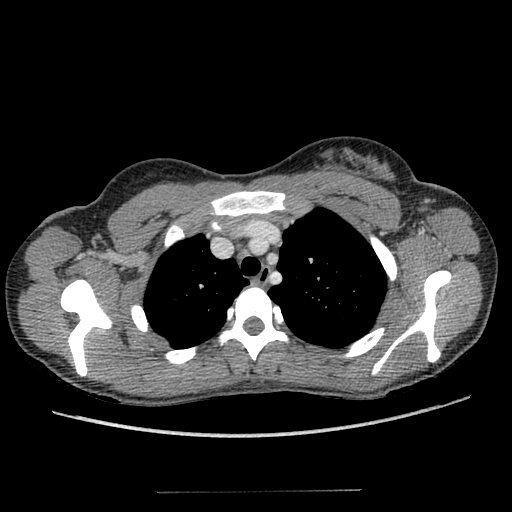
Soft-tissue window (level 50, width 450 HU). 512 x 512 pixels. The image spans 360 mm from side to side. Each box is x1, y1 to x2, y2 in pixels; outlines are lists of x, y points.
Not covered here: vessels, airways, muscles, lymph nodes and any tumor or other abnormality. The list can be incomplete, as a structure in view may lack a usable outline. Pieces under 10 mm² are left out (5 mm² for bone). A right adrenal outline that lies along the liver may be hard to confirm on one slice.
Axial CT image, female, 16 years old, IV and oral contrast given.
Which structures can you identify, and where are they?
- Spinal canal: x1=243 y1=316 x2=264 y2=335
- Right lung: outline [195, 237, 204, 240, 209, 254, 216, 260, 233, 261, 244, 282, 225, 308, 225, 317, 215, 332, 192, 345, 177, 347, 152, 326, 145, 308, 146, 295, 163, 255, 177, 244]
- Left lung: outline [317, 209, 331, 212, 350, 226, 370, 247, 385, 276, 385, 291, 371, 325, 360, 336, 338, 347, 314, 343, 296, 334, 286, 322, 282, 308, 269, 293, 283, 281, 278, 263, 284, 233]
- Esophagus: x1=257 y1=266 x2=269 y2=283
- Right breast: outline [152, 159, 179, 160, 204, 170, 215, 179, 189, 183, 161, 183, 120, 201, 103, 201, 100, 199, 100, 195, 105, 187, 122, 170, 138, 162]
- Left breast: outline [333, 137, 363, 138, 394, 151, 405, 161, 419, 183, 419, 202, 414, 207, 409, 207, 385, 186, 341, 170, 281, 170, 272, 167, 308, 144]
- Bones: outline [80, 279, 87, 282, 91, 287, 96, 301, 111, 323, 107, 329, 103, 330, 102, 328, 93, 326, 86, 334, 83, 343, 87, 368, 85, 375, 80, 375, 76, 371, 68, 344, 69, 335, 79, 323, 80, 317, 76, 312, 65, 310, 60, 303, 61, 295, 66, 287]; x1=131 y1=306 x2=147 y2=332; x1=165 y1=225 x2=183 y2=245; x1=166 y1=348 x2=194 y2=364; x1=211 y1=191 x2=285 y2=216; x1=212 y1=222 x2=218 y2=228; outline [252, 287, 263, 290, 271, 303, 271, 307, 276, 306, 279, 308, 282, 320, 278, 322, 273, 312, 271, 314, 271, 322, 275, 330, 283, 332, 286, 336, 285, 340, 274, 340, 265, 344, 255, 359, 251, 357, 240, 341, 231, 338, 223, 342, 220, 338, 226, 330, 230, 330, 233, 327, 236, 319, 235, 312, 228, 318, 228, 310, 230, 308, 234, 309, 241, 293]; outline [378, 328, 382, 328, 383, 332, 375, 345, 359, 355, 347, 355, 351, 350, 352, 346, 357, 341]; outline [373, 238, 377, 239, 392, 255, 396, 266, 396, 274, 394, 279, 391, 279, 374, 250, 371, 243]; outline [440, 270, 449, 272, 451, 274, 451, 278, 446, 284, 437, 290, 435, 297, 437, 312, 433, 337, 434, 343, 440, 352, 439, 357, 434, 361, 428, 360, 427, 338, 423, 331, 418, 330, 400, 341, 390, 352, 379, 370, 373, 374, 372, 370, 374, 365, 391, 345, 420, 318, 425, 307, 423, 284, 428, 276]
- Skin surface: outline [338, 136, 367, 138, 392, 149, 420, 179, 462, 197, 478, 214, 493, 240, 497, 277, 487, 322, 472, 348, 445, 371, 374, 399, 339, 399, 281, 392, 218, 397, 173, 405, 130, 405, 74, 389, 29, 356, 17, 342, 4, 299, 6, 274, 19, 247, 50, 215, 87, 204, 116, 174, 143, 160, 171, 158, 222, 174, 243, 174, 270, 166, 308, 144]